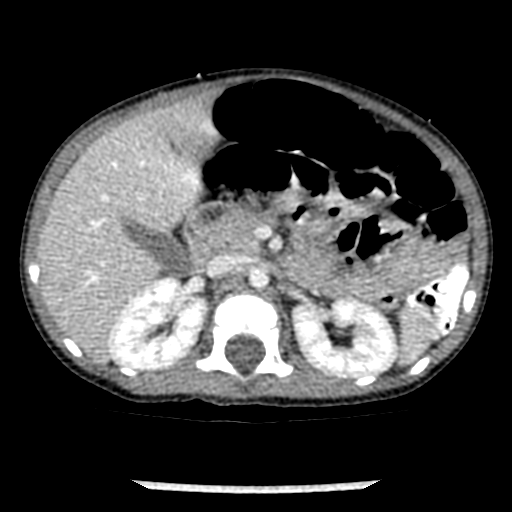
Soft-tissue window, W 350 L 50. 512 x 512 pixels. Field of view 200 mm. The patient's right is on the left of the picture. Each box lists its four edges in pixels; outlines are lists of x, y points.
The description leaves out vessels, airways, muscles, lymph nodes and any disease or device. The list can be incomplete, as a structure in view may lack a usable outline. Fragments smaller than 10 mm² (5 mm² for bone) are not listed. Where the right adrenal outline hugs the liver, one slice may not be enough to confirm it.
Transverse CT slice, boy, younger than 2 years, with intravenous and oral contrast.
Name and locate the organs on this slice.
[{"structure": "liver", "location": ["outline (214, 88) (220, 90) (209, 105) (208, 118) (215, 140) (199, 162) (201, 190) (189, 210) (169, 226) (123, 211) (115, 218) (116, 227) (128, 245) (158, 273) (142, 285) (116, 314) (105, 341) (109, 359) (99, 363) (61, 331) (44, 301) (38, 252) (52, 196) (83, 153) (108, 131) (145, 112)"]},
{"structure": "right kidney", "location": ["outline (163, 278) (175, 278) (180, 284) (173, 300) (177, 308) (195, 297) (202, 297) (207, 302) (195, 344) (183, 359) (162, 369) (140, 370) (116, 363) (109, 353) (108, 339) (120, 312) (138, 291)"]},
{"structure": "gallbladder", "location": ["outline (123, 213) (151, 222) (177, 240) (189, 256) (191, 271) (183, 276) (173, 275) (161, 270) (144, 258) (127, 241) (118, 226) (118, 216)"]},
{"structure": "duodenum", "location": ["outline (213, 201) (225, 203) (228, 213) (208, 229) (205, 235) (205, 240) (209, 246) (211, 254) (205, 262) (204, 268) (197, 272) (194, 268) (192, 256) (184, 239) (183, 225) (188, 214) (193, 209) (202, 204)", "left=280, top=253, right=301, bottom=272"]},
{"structure": "small intestine", "location": ["outline (389, 129) (401, 129) (417, 136) (438, 157) (467, 211) (470, 227) (467, 259) (453, 262) (443, 273) (412, 288) (391, 309) (382, 309) (355, 296) (325, 296) (297, 283) (290, 276) (299, 273) (304, 258) (291, 241) (284, 217) (271, 211) (267, 203) (255, 205) (239, 190) (210, 187) (203, 180) (205, 160) (219, 147) (232, 143) (295, 154) (333, 172) (372, 170) (378, 166) (382, 142)"]},
{"structure": "pancreas", "location": ["left=209, top=213, right=277, bottom=247"]},
{"structure": "large intestine", "location": ["outline (266, 77) (294, 78) (321, 86) (349, 98) (371, 113) (385, 128) (375, 165) (366, 169) (337, 170) (300, 153) (232, 141) (221, 136) (211, 118) (211, 109) (221, 92) (234, 84)", "outline (459, 262) (468, 266) (470, 271) (469, 279) (463, 289) (457, 318) (453, 327) (444, 337) (436, 340) (431, 321) (421, 312) (409, 306) (406, 303) (406, 297) (415, 289) (443, 276) (453, 265)"]},
{"structure": "spinal canal", "location": ["left=227, top=336, right=263, bottom=367"]},
{"structure": "stomach", "location": ["left=230, top=203, right=248, bottom=213"]},
{"structure": "left kidney", "location": ["outline (344, 298) (371, 304) (391, 326) (396, 355) (385, 371) (361, 377) (341, 377) (317, 369) (303, 355) (293, 328) (294, 308) (305, 305) (315, 310) (330, 344) (350, 348) (354, 325) (342, 324) (332, 314) (332, 303)"]},
{"structure": "spleen", "location": ["left=398, top=307, right=432, bottom=366"]},
{"structure": "bones", "location": ["left=30, top=267, right=37, bottom=279", "left=64, top=339, right=81, bottom=356", "outline (237, 295) (260, 298) (270, 304) (275, 311) (277, 318) (274, 326) (278, 330) (279, 357) (292, 368) (287, 375) (256, 372) (266, 354) (266, 349) (264, 343) (256, 335) (243, 331) (231, 336) (224, 346) (225, 358) (236, 374) (220, 369) (203, 370) (196, 365) (197, 361) (207, 358) (212, 353) (213, 329) (217, 325) (215, 321) (217, 308) (228, 298)", "left=356, top=376, right=374, bottom=385", "left=410, top=357, right=429, bottom=374", "left=463, top=291, right=475, bottom=311"]},
{"structure": "skin surface", "location": ["outline (225, 71) (321, 78) (380, 94) (430, 124) (449, 141) (470, 168) (481, 190) (491, 225) (493, 259) (489, 290) (479, 321) (465, 345) (439, 373) (419, 388) (386, 401) (328, 409) (222, 407) (200, 403) (141, 404) (116, 397) (76, 375) (54, 355) (39, 334) (22, 293) (19, 251) (30, 197) (52, 154) (83, 122) (120, 100) (183, 78)"]}]